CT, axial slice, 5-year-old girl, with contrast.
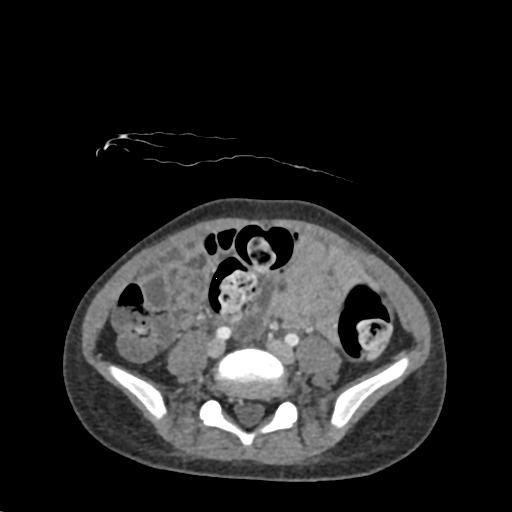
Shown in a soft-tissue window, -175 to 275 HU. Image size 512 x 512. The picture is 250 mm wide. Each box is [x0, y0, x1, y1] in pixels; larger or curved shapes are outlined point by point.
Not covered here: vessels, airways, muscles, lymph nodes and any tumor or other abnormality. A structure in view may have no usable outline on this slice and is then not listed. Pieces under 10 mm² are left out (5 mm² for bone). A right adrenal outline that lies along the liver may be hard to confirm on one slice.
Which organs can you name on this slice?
Large intestine and small intestine.
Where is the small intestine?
Outline 229,226 234,226 236,231 230,249 214,262 209,272 205,305 195,312 190,326 181,330 179,320 170,307 149,304 137,275 153,257 166,248 192,236; outline 294,230 318,238 351,256 375,283 357,278 348,284 337,309 333,343 313,327 284,328 275,316 257,336 244,340 235,338 232,325 246,315 259,293 262,280 280,272 293,260 297,247.
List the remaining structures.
Large intestine: outline 130,281 141,285 150,308 170,310 178,325 177,335 172,342 155,357 142,363 130,361 119,353 115,344 116,333 111,323 114,302 121,289; outline 253,221 286,226 295,241 293,256 277,271 260,274 256,293 244,315 236,321 226,321 216,317 210,309 208,280 215,263 232,251 238,230; outline 358,280 369,283 382,295 392,320 387,345 378,356 366,361 357,361 344,354 336,330 342,300 349,286
Bones: outline 111,367 117,368 142,380 154,388 161,396 165,412 158,418 155,416 134,393 115,378 111,372; outline 210,400 213,400 219,404 221,414 226,421 245,434 253,434 253,438 249,444 245,444 239,436 232,431 213,425 206,425 204,423 204,421 200,417 200,410 202,406; [219, 349, 283, 381]; outline 284,402 289,402 295,407 296,419 290,427 279,428 272,431 263,432 262,429 272,421 277,409; outline 403,358 407,360 407,365 399,376 384,383 372,391 361,401 343,425 338,427 332,422 336,402 341,394 353,386 381,373
Skin surface: outline 223,198 293,199 323,206 382,247 424,290 441,325 446,386 441,410 432,429 407,456 375,473 339,480 284,482 201,476 133,461 100,443 81,423 68,397 63,376 65,339 81,299 118,258 150,233 195,206